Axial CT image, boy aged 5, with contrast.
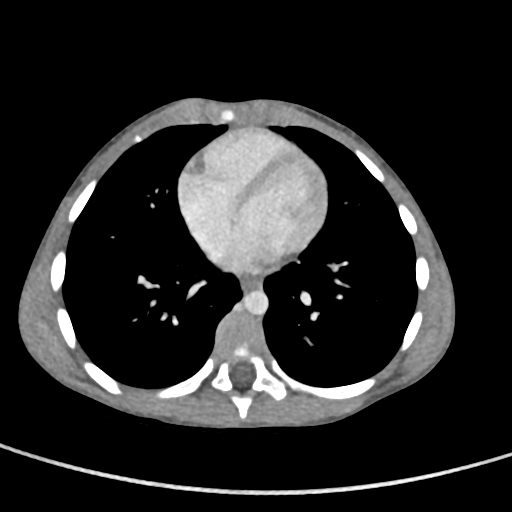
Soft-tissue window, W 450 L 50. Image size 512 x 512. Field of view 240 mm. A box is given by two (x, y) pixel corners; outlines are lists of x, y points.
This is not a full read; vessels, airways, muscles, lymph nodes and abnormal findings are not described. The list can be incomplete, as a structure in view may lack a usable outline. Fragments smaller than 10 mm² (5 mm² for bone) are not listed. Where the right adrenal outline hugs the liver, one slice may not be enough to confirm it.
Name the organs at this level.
Spinal canal, right lung, left lung, heart and esophagus.
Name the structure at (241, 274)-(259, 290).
Esophagus.
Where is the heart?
Outline (243, 126) (263, 128) (290, 142) (318, 167) (326, 185) (324, 216) (310, 240) (276, 265) (250, 272) (232, 271) (215, 264) (194, 238) (178, 200) (180, 175) (188, 162) (226, 131).
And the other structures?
- Spinal canal: outline (239, 360) (247, 361) (256, 373) (256, 377) (252, 384) (243, 391) (238, 390) (229, 379) (229, 373) (231, 368)
- Right lung: outline (176, 126) (223, 127) (220, 133) (187, 158) (175, 179) (175, 199) (188, 236) (214, 269) (236, 280) (241, 295) (216, 323) (211, 349) (194, 373) (168, 385) (144, 387) (113, 377) (92, 359) (80, 342) (64, 298) (68, 245) (76, 221) (106, 173) (131, 148) (157, 132) with a hole (139, 273) (156, 281) (162, 288) (145, 290) (137, 286) (135, 277) with a hole (201, 276) (210, 283) (189, 300) (184, 309) (185, 292) with a hole (153, 297) (158, 299) (158, 303) (146, 316) (147, 303) with a hole (163, 309) (178, 316) (180, 324) (177, 327) (173, 328) (168, 320) (161, 322) (158, 319)
- Left lung: outline (289, 128) (313, 130) (348, 150) (387, 193) (413, 247) (415, 303) (401, 341) (380, 369) (352, 383) (313, 385) (293, 377) (282, 368) (266, 338) (264, 319) (270, 308) (270, 298) (264, 288) (265, 282) (285, 269) (300, 266) (321, 243) (331, 219) (330, 182) (326, 173) (315, 158) (287, 134) with a hole (331, 257) (337, 261) (350, 261) (338, 276) (352, 285) (353, 290) (337, 286) (331, 280) (331, 274) (324, 266) with a hole (300, 288) (312, 294) (313, 306) (322, 312) (315, 322) (307, 318) (309, 310) (297, 298) with a hole (304, 333) (316, 345) (313, 348) (310, 349) (301, 339)
- Bones: (51, 252)-(65, 290); (57, 309)-(74, 347); (69, 181)-(95, 221); outline (86, 363) (94, 365) (111, 378) (115, 382) (120, 392) (112, 393) (100, 385) (87, 372) (84, 366); outline (210, 359) (213, 363) (211, 371) (201, 380) (198, 386) (193, 391) (176, 397) (166, 398) (160, 397) (158, 395) (160, 392) (191, 378); (212, 363)-(231, 390); (222, 111)-(233, 119); (232, 397)-(251, 418); outline (252, 357) (259, 358) (263, 362) (266, 370) (274, 378) (283, 384) (286, 393) (281, 399) (277, 400) (265, 390) (255, 390) (252, 387) (256, 379) (256, 368) (251, 360); outline (272, 361) (275, 361) (280, 370) (287, 377) (302, 385) (312, 388) (336, 388) (356, 384) (370, 379) (373, 380) (373, 383) (365, 391) (355, 396) (340, 399) (326, 398) (306, 390) (293, 388) (273, 369); outline (357, 150) (365, 155) (378, 168) (383, 176) (382, 180) (378, 179) (373, 175) (366, 167) (356, 153); (399, 205)-(416, 233); (402, 312)-(421, 349); (416, 258)-(429, 289)
- Skin surface: outline (188, 98) (221, 101) (267, 99) (302, 106) (355, 134) (396, 175) (425, 218) (443, 255) (453, 288) (455, 315) (451, 339) (441, 358) (425, 375) (331, 423) (197, 431) (173, 427) (106, 406) (62, 384) (33, 358) (20, 332) (19, 302) (32, 260) (64, 196) (91, 159) (123, 129) (166, 104)